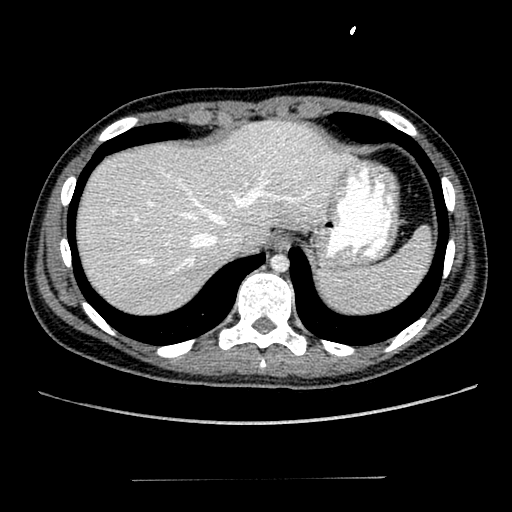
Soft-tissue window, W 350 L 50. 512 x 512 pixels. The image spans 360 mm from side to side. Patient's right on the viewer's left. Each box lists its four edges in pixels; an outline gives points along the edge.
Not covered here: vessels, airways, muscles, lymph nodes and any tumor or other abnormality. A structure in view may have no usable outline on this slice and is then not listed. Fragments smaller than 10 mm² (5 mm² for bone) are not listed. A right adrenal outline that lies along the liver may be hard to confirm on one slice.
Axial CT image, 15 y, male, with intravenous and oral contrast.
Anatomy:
Spinal canal at left=254, top=317, right=274, bottom=335. Right lung at outline (164, 123) (180, 126) (182, 134) (108, 153) (85, 180) (75, 209) (73, 233) (79, 264) (91, 289) (123, 314) (143, 318) (163, 316) (190, 303) (207, 282) (231, 262) (259, 254) (264, 259) (241, 280) (231, 307) (218, 323) (194, 337) (158, 345) (122, 333) (85, 297) (74, 273) (68, 240) (68, 210) (81, 173) (105, 142) (133, 128). Left lung: outline (337, 112) (374, 118) (411, 138) (437, 174) (447, 215) (443, 265) (433, 298) (415, 320) (397, 333) (372, 343) (350, 344) (325, 339) (303, 323) (296, 308) (290, 251) (298, 250) (305, 257) (313, 289) (328, 310) (346, 318) (376, 316) (406, 301) (428, 275) (438, 247) (438, 212) (432, 186) (414, 155) (391, 139) (360, 141) (351, 137) (333, 119). The esophagus is at left=271, top=234, right=289, bottom=246. Liver at outline (264, 120) (294, 120) (306, 124) (318, 131) (332, 148) (356, 157) (337, 175) (321, 223) (308, 231) (270, 229) (268, 242) (263, 248) (236, 256) (217, 267) (186, 302) (173, 310) (133, 314) (105, 299) (88, 279) (77, 244) (79, 206) (94, 169) (106, 157) (120, 150) (153, 142) (206, 146) (224, 139) (245, 124). The spleen is at outline (425, 225) (430, 227) (432, 237) (429, 265) (416, 287) (399, 304) (368, 315) (351, 315) (328, 305) (316, 284) (316, 268) (363, 268) (381, 264) (391, 258) (420, 226). Stomach at outline (359, 159) (384, 165) (397, 180) (399, 209) (393, 246) (373, 263) (320, 266) (312, 239) (324, 222) (340, 175). Skeleton at left=60, top=239, right=71, bottom=266; left=61, top=177, right=75, bottom=204; outline (85, 303) (88, 304) (104, 320) (113, 332) (113, 334) (108, 333) (93, 321) (83, 307); outline (126, 118) (134, 118) (136, 120) (133, 125) (126, 130) (107, 139) (100, 139) (100, 136) (105, 129) (115, 122); left=158, top=340, right=192, bottom=357; outline (260, 273) (276, 274) (290, 287) (292, 296) (287, 324) (305, 341) (305, 351) (301, 355) (296, 355) (286, 345) (278, 342) (265, 347) (260, 347) (254, 342) (237, 343) (227, 349) (220, 347) (220, 333) (224, 329) (234, 327) (240, 321) (241, 315) (237, 302) (241, 287) (250, 276) with a hole (264, 316) (269, 317) (276, 327) (267, 334) (260, 334) (252, 325); left=323, top=340, right=352, bottom=356; outline (381, 111) (388, 111) (402, 117) (412, 125) (415, 130) (415, 133) (412, 135) (397, 128) (380, 113); outline (423, 318) (425, 322) (415, 335) (396, 348) (389, 351) (386, 350) (403, 330); left=442, top=178, right=455, bottom=210; left=444, top=240, right=454, bottom=276. Outer skin contour: outline (313, 80) (355, 84) (394, 98) (427, 122) (459, 159) (477, 201) (487, 249) (483, 302) (475, 319) (461, 336) (418, 363) (368, 383) (323, 391) (259, 391) (165, 383) (121, 373) (65, 349) (44, 330) (26, 293) (26, 239) (38, 196) (50, 171) (79, 136) (116, 108) (159, 92) (181, 88) (271, 86).